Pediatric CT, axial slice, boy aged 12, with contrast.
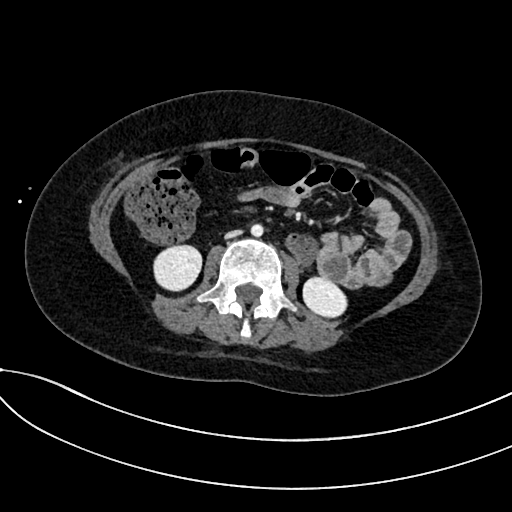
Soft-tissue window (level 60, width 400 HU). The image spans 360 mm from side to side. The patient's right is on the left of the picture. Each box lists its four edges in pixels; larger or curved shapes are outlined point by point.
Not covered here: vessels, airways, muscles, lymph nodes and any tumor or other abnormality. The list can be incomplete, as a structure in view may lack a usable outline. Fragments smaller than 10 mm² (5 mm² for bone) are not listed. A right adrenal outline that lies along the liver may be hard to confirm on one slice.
Outlined structures:
| Structure | Location |
|---|---|
| Small intestine | left=180, top=154, right=204, bottom=182; outline (230, 146) (305, 152) (315, 163) (344, 167) (355, 176) (367, 179) (378, 196) (390, 201) (401, 217) (399, 227) (408, 230) (413, 238) (411, 251) (392, 282) (382, 287) (365, 285) (351, 290) (320, 275) (316, 268) (316, 259) (323, 248) (320, 234) (334, 231) (363, 235) (365, 242) (349, 256) (353, 265) (368, 248) (378, 254) (383, 251) (386, 240) (375, 230) (377, 220) (365, 213) (349, 193) (342, 194) (329, 183) (314, 187) (312, 194) (295, 207) (283, 207) (262, 199) (239, 201) (238, 192) (272, 183) (255, 163) (237, 173) (215, 169) (209, 160) (210, 151) |
| Large intestine | outline (161, 167) (178, 169) (201, 198) (201, 203) (195, 211) (193, 234) (186, 241) (177, 244) (161, 245) (150, 241) (123, 212) (126, 192) (147, 173); left=284, top=232, right=320, bottom=267 |
| Right kidney | left=153, top=244, right=202, bottom=291 |
| Left kidney | left=302, top=277, right=347, bottom=318 |
| Bones | outline (244, 240) (256, 240) (273, 249) (280, 264) (279, 280) (282, 294) (295, 306) (293, 310) (283, 305) (273, 317) (256, 317) (254, 311) (260, 304) (263, 291) (251, 281) (241, 283) (234, 288) (235, 300) (241, 308) (239, 316) (230, 312) (220, 312) (210, 299) (199, 299) (217, 284) (222, 258) (228, 248); left=241, top=323, right=249, bottom=336 |
| Skin surface | outline (212, 90) (249, 90) (331, 104) (383, 128) (428, 162) (461, 211) (473, 241) (481, 275) (481, 303) (475, 326) (464, 346) (451, 360) (427, 375) (408, 381) (342, 397) (318, 397) (243, 381) (197, 381) (136, 371) (81, 347) (52, 324) (32, 294) (24, 261) (28, 222) (44, 186) (74, 152) (121, 118) (159, 102) |